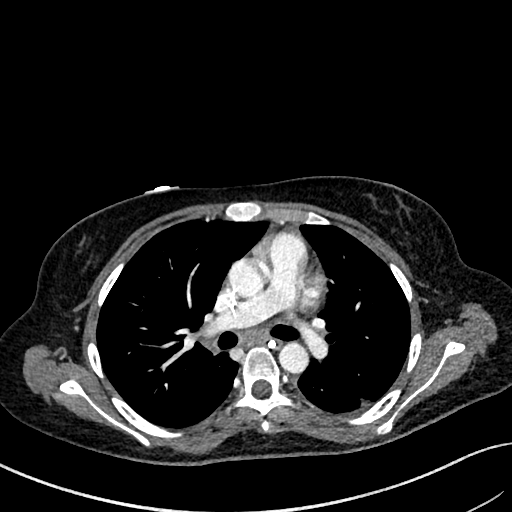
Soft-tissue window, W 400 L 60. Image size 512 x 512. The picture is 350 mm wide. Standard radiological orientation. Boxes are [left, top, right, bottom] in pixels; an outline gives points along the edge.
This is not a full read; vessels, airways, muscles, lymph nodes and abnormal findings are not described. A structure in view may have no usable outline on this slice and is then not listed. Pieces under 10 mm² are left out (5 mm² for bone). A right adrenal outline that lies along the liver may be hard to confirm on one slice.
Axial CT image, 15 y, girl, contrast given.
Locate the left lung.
Outline 304,224 337,226 366,245 388,266 410,310 411,335 401,371 381,397 349,412 331,413 319,408 302,394 297,384 311,360 320,360 328,352 325,322 318,316 327,291 327,278 300,231; 66.7 cm².
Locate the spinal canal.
At [251, 379, 271, 398].
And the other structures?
Right breast: [73, 228, 106, 275]; 5.8 cm²
Right lung: outline 193,219 262,221 265,231 230,266 213,307 201,325 194,331 186,329 183,332 186,349 196,342 211,348 224,332 232,332 236,336 237,342 228,352 238,365 231,389 222,403 201,421 187,427 171,428 144,418 115,390 102,368 96,326 106,297 138,249 158,232; 104.1 cm²
Esophagus: [262, 337, 283, 352]; 1.1 cm²
Left breast: outline 377,189 386,189 395,192 416,209 420,223 420,233 418,235 408,235 402,232 381,218 364,203 360,197 360,193 363,191; 7.8 cm²
Bones: outline 68,380 75,381 81,387 91,402 104,413 120,424 137,432 144,437 148,441 148,445 141,442 133,434 108,420 83,396 79,394 67,394 63,392 60,389 60,385; outline 91,343 95,346 99,356 100,368 102,373 101,377 94,371 89,361 87,349; outline 120,264 122,265 122,267 119,274 107,292 103,301 101,304 99,304 98,296 102,286 110,274; outline 113,398 116,398 124,402 135,413 152,425 172,434 179,435 172,437 161,437 142,431 130,423 119,412 112,401; [226, 203, 259, 220]; outline 258,347 265,348 275,362 279,372 277,390 281,395 287,398 291,404 274,406 263,415 257,409 247,405 236,405 245,395 243,375 245,358 253,348 with a hole 260,378 267,380 272,386 272,394 265,400 257,400 250,393 252,384; [262, 421, 268, 430]; [306, 212, 328, 223]; outline 395,390 399,390 398,397 393,405 382,416 373,421 363,424 356,424 351,422 351,420 361,417 386,395; outline 451,341 463,344 463,350 459,353 448,356 444,360 436,376 428,386 410,399 401,408 399,413 393,417 391,428 388,431 378,432 378,428 394,415 394,412 397,408 433,375 440,364 446,346; outline 391,264 394,265 407,280 411,289 411,298 409,300 394,275 390,266; outline 416,334 418,334 421,339 420,351 415,364 408,371 407,367 409,360 410,345 413,337
Skin surface: outline 310,176 365,178 406,190 441,216 467,264 510,284 509,388 405,437 353,453 277,456 191,466 154,465 92,451 38,431 1,408 1,332 31,304 46,254 70,227 98,210 159,187 218,188